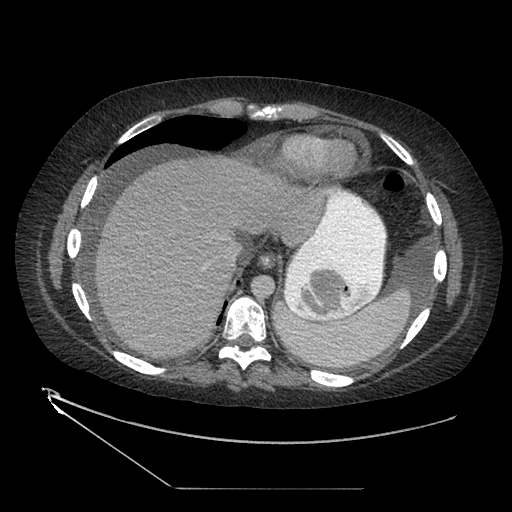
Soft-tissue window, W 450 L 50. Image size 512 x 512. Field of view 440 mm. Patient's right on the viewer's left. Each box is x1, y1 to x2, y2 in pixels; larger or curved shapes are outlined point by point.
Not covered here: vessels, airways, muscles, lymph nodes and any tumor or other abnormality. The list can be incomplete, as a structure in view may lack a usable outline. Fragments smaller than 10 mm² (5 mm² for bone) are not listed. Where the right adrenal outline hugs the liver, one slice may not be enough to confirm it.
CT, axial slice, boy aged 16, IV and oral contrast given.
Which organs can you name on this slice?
Liver, right lung, spinal canal, esophagus, spleen, heart, stomach and large intestine.
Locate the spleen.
Outline [402, 285, 406, 285, 410, 292, 409, 313, 402, 331, 387, 348, 353, 365, 321, 367, 297, 358, 286, 349, 272, 322, 277, 299, 283, 300, 289, 311, 304, 321, 327, 323, 360, 312].
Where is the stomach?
Outline [333, 190, 346, 190, 358, 195, 381, 218, 385, 226, 382, 280, 377, 293, 351, 313, 333, 319, 311, 319, 290, 307, 285, 295, 285, 280, 292, 257, 317, 228].
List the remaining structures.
Liver: outline [204, 155, 221, 155, 247, 162, 293, 186, 321, 187, 325, 193, 323, 209, 309, 235, 294, 246, 287, 245, 270, 230, 236, 229, 234, 235, 241, 244, 241, 250, 208, 338, 182, 355, 145, 355, 120, 338, 100, 303, 95, 282, 95, 255, 100, 232, 114, 201, 141, 173, 163, 162]
Right lung: outline [181, 116, 234, 118, 245, 125, 245, 130, 227, 144, 216, 149, 204, 147, 200, 149, 181, 143, 163, 141, 145, 145, 114, 161, 109, 161, 114, 151, 131, 138, 167, 120]
Spinal canal: x1=237 y1=334 x2=253 y2=347
Esophagus: x1=258 y1=252 x2=273 y2=267
Heart: outline [294, 133, 345, 138, 354, 146, 355, 162, 345, 175, 329, 181, 307, 182, 291, 177, 279, 166, 278, 147, 286, 136]
Large intestine: x1=376 y1=169 x2=408 y2=195
Bones: x1=67 y1=229 x2=81 y2=257; outline [75, 283, 79, 284, 86, 296, 89, 307, 88, 313, 91, 319, 89, 319, 80, 309, 74, 297, 72, 285]; outline [94, 176, 97, 180, 96, 188, 91, 199, 82, 207, 80, 204, 84, 192, 88, 182]; outline [116, 351, 141, 359, 154, 367, 163, 368, 164, 370, 161, 373, 157, 374, 142, 373, 116, 359, 113, 353]; outline [146, 116, 155, 116, 157, 122, 154, 125, 145, 128, 142, 131, 136, 133, 122, 142, 118, 141, 129, 129, 140, 122]; outline [227, 345, 231, 347, 237, 346, 237, 348, 241, 352, 247, 352, 253, 347, 260, 346, 266, 350, 270, 355, 270, 358, 268, 360, 256, 359, 250, 362, 243, 369, 234, 359, 230, 357, 221, 358, 218, 355, 219, 351]; x1=224 y1=297 x2=266 y2=341; outline [267, 106, 282, 108, 280, 111, 275, 112, 275, 117, 273, 114, 271, 115, 271, 117, 267, 117, 264, 115, 254, 117, 252, 116, 255, 112, 258, 110, 261, 111]; x1=311 y1=369 x2=352 y2=387; outline [381, 134, 390, 137, 397, 142, 409, 154, 413, 162, 409, 164, 404, 161, 382, 138]; outline [426, 308, 429, 310, 429, 314, 424, 324, 419, 331, 401, 348, 400, 346, 406, 338, 408, 329, 413, 321]; outline [429, 193, 435, 199, 440, 210, 441, 223, 439, 224, 434, 221, 427, 207, 426, 196]; x1=433 y1=250 x2=446 y2=281
Skin surface: outline [202, 76, 293, 78, 378, 94, 421, 110, 451, 134, 491, 199, 503, 246, 501, 275, 491, 321, 477, 350, 457, 374, 426, 389, 398, 397, 325, 409, 274, 411, 203, 405, 147, 395, 75, 369, 46, 347, 26, 312, 14, 262, 18, 215, 36, 175, 67, 130, 104, 98, 136, 86]